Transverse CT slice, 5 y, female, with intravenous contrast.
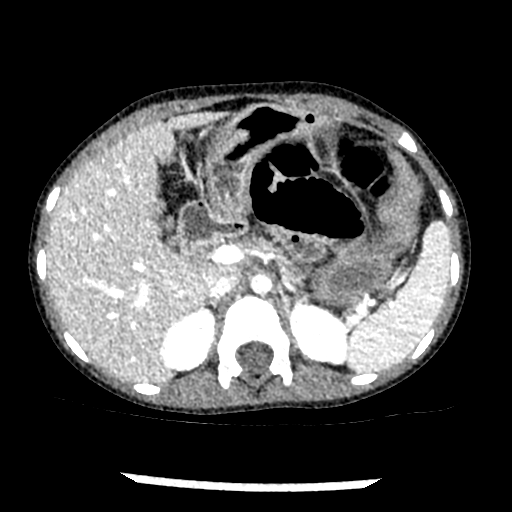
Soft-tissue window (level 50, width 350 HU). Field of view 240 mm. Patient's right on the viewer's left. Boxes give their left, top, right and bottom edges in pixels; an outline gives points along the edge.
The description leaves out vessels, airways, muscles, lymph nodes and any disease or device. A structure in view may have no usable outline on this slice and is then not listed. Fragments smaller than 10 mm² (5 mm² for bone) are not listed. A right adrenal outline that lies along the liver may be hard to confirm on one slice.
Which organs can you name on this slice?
Liver, large intestine, right kidney, duodenum, right adrenal gland, stomach, spinal canal, pancreas, small intestine, left adrenal gland, left kidney and spleen.
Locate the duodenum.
Outline (196, 199) (202, 199) (214, 214) (220, 218) (246, 220) (249, 223) (249, 229) (241, 235) (220, 237) (213, 242) (201, 243) (196, 246) (192, 253) (184, 254) (179, 244) (179, 215) (186, 204); about 4.9 cm² on this slice.
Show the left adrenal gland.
At left=278, top=285, right=291, bottom=317.
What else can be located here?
- Liver: outline (218, 111) (230, 113) (202, 126) (173, 131) (175, 144) (172, 152) (156, 164) (157, 189) (153, 210) (159, 239) (164, 244) (185, 257) (202, 258) (213, 264) (235, 264) (241, 275) (219, 277) (209, 287) (199, 306) (166, 327) (158, 344) (157, 356) (171, 372) (170, 378) (156, 382) (118, 378) (97, 365) (77, 343) (52, 297) (47, 273) (47, 239) (54, 212) (76, 176) (95, 158) (133, 132) (151, 122) (164, 123) (174, 116); about 59.8 cm² on this slice
- Large intestine: outline (159, 198) (165, 200) (165, 211) (173, 217) (173, 231) (177, 239) (177, 243) (175, 246) (171, 246) (166, 243) (167, 233) (163, 228) (160, 219) (155, 211) (155, 205); outline (388, 146) (396, 148) (404, 156) (423, 186) (423, 196) (419, 209) (419, 229) (411, 246) (396, 257) (394, 256) (394, 238) (383, 228) (377, 216) (378, 205) (391, 193) (395, 186) (395, 179) (386, 150); about 7.8 cm² on this slice
- Right kidney: outline (203, 308) (209, 309) (214, 317) (213, 335) (207, 355) (200, 364) (191, 369) (173, 370) (167, 368) (163, 364) (159, 353) (166, 330) (180, 318); about 5.6 cm² on this slice
- Right adrenal gland: left=203, top=298, right=217, bottom=308
- Stomach: outline (257, 103) (279, 104) (322, 114) (334, 119) (337, 129) (329, 149) (318, 137) (311, 135) (285, 137) (263, 148) (250, 162) (245, 176) (249, 211) (240, 217) (225, 217) (212, 209) (209, 200) (205, 165) (208, 143) (226, 121); outline (378, 232) (389, 235) (393, 240) (393, 259) (386, 279) (350, 305) (335, 305) (317, 299) (311, 287) (317, 269) (327, 261) (368, 241); about 23.4 cm² on this slice
- Spinal canal: left=236, top=341, right=273, bottom=371
- Pancreas: outline (249, 233) (253, 233) (267, 240) (283, 250) (284, 253) (272, 253) (254, 247) (240, 246) (236, 243) (239, 238); left=282, top=260, right=306, bottom=287; about 2.1 cm² on this slice
- Small intestine: outline (292, 138) (304, 138) (314, 145) (322, 163) (322, 174) (348, 195) (361, 211) (366, 236) (339, 255) (326, 248) (322, 259) (299, 262) (252, 213) (247, 189) (252, 163) (272, 144); outline (342, 131) (349, 132) (357, 139) (371, 145) (383, 160) (393, 180) (391, 190) (383, 197) (376, 200) (369, 198) (347, 183) (333, 168) (331, 164) (332, 142) (335, 136); about 27.6 cm² on this slice
- Left kidney: outline (299, 303) (326, 310) (341, 322) (346, 343) (345, 358) (341, 363) (335, 364) (314, 359) (302, 350) (290, 325) (292, 309); about 5.6 cm² on this slice
- Spleen: outline (435, 221) (443, 222) (449, 232) (450, 262) (445, 293) (433, 321) (411, 351) (395, 364) (366, 372) (350, 369) (347, 365) (350, 335) (383, 303) (393, 300) (408, 281) (422, 251) (424, 233); about 15.8 cm² on this slice
- Skeleton: left=37, top=250, right=46, bottom=279; left=46, top=187, right=59, bottom=211; left=64, top=332, right=88, bottom=361; left=134, top=383, right=159, bottom=394; outline (246, 296) (259, 298) (272, 308) (278, 317) (280, 327) (289, 340) (287, 355) (292, 376) (287, 385) (280, 374) (272, 373) (269, 368) (274, 354) (272, 347) (257, 339) (246, 341) (236, 348) (235, 358) (242, 370) (238, 375) (230, 378) (229, 385) (226, 388) (223, 387) (218, 379) (220, 359) (217, 348) (225, 319) (230, 309); left=351, top=373, right=376, bottom=385; left=398, top=132, right=416, bottom=152; left=412, top=329, right=433, bottom=358; left=439, top=190, right=452, bottom=215; left=449, top=253, right=459, bottom=284
- Outer skin contour: outline (282, 81) (330, 84) (366, 98) (411, 128) (441, 164) (463, 205) (471, 250) (467, 289) (451, 331) (437, 351) (405, 379) (374, 395) (336, 407) (188, 415) (150, 409) (111, 393) (86, 377) (61, 353) (47, 331) (34, 299) (28, 248) (34, 211) (45, 185) (61, 162) (86, 137) (116, 113) (145, 96) (185, 86)